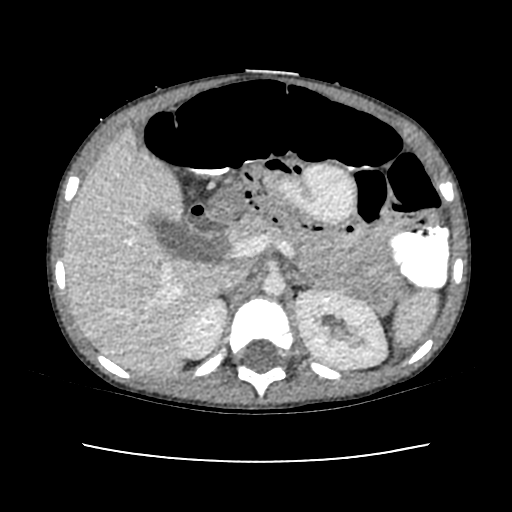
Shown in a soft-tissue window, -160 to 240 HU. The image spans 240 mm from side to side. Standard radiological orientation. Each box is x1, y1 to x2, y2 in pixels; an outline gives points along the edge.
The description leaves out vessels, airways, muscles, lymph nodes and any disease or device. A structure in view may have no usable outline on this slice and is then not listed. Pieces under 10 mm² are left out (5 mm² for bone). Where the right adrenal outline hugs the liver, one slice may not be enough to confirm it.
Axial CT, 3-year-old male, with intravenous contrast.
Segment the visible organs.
Liver: outline [132, 126, 136, 127, 135, 141, 139, 149, 169, 169, 181, 192, 181, 220, 155, 211, 145, 217, 147, 230, 158, 250, 172, 260, 206, 268, 224, 268, 254, 257, 258, 262, 256, 269, 236, 287, 203, 301, 182, 320, 176, 330, 174, 344, 183, 364, 177, 373, 166, 377, 131, 371, 99, 351, 78, 324, 66, 285, 63, 246, 73, 201, 103, 150]
Large intestine: outline [252, 77, 272, 77, 303, 84, 376, 114, 400, 131, 405, 139, 405, 148, 380, 167, 345, 168, 331, 161, 305, 163, 293, 157, 271, 156, 222, 177, 203, 177, 180, 171, 140, 146, 138, 131, 151, 112, 210, 86]; outline [425, 213, 440, 215, 450, 231, 448, 278, 446, 284, 438, 290, 427, 286, 416, 287, 408, 282, 396, 266, 388, 246, 390, 233, 401, 221]
Gallbladder: outline [155, 213, 175, 221, 195, 234, 224, 242, 229, 252, 227, 263, 222, 266, 207, 266, 190, 263, 166, 254, 158, 246, 148, 227, 148, 217]
Right kidney: x1=177 y1=299 x2=226 y2=360
Duodenum: x1=185 y1=201 x2=229 y2=237
Stomach: x1=209 y1=188 x2=243 y2=218
Pancreas: outline [246, 214, 254, 214, 259, 216, 269, 223, 279, 234, 277, 236, 252, 236, 236, 243, 230, 244, 228, 242, 230, 230, 236, 222]
Small intestine: outline [409, 148, 427, 167, 445, 207, 440, 211, 423, 211, 403, 217, 389, 229, 385, 240, 389, 256, 402, 279, 413, 289, 403, 294, 384, 316, 377, 313, 367, 300, 351, 292, 306, 282, 296, 269, 293, 245, 272, 222, 248, 206, 231, 182, 239, 171, 275, 157, 293, 159, 306, 165, 331, 163, 355, 171, 384, 168]
Spinal canal: x1=242 y1=338 x2=278 y2=372
Left kidney: outline [309, 288, 344, 292, 367, 303, 383, 328, 388, 346, 387, 357, 377, 365, 353, 370, 335, 369, 316, 360, 300, 335, 294, 312, 296, 297]
Spleen: x1=393 y1=288 x2=438 y2=346
Skeleton: x1=55 y1=261 x2=65 y2=288; x1=65 y1=177 x2=79 y2=200; x1=98 y1=356 x2=129 y2=377; x1=195 y1=354 x2=222 y2=375; x1=229 y1=298 x2=292 y2=352; outline [242, 366, 258, 374, 263, 374, 278, 367, 284, 372, 285, 376, 281, 379, 270, 382, 261, 395, 249, 381, 241, 379, 238, 376, 238, 370]; x1=311 y1=363 x2=339 y2=379; x1=409 y1=340 x2=432 y2=363; x1=439 y1=182 x2=453 y2=200; x1=453 y1=259 x2=462 y2=282
Outer skin contour: outline [249, 77, 285, 77, 333, 85, 375, 100, 418, 124, 451, 168, 469, 225, 471, 265, 468, 292, 448, 341, 437, 356, 412, 378, 372, 395, 347, 401, 286, 409, 221, 409, 165, 401, 117, 388, 89, 369, 67, 342, 50, 299, 46, 247, 56, 192, 78, 148, 104, 118, 146, 94, 188, 83]